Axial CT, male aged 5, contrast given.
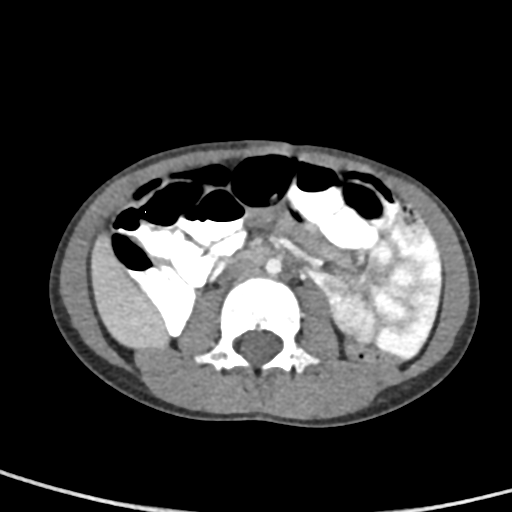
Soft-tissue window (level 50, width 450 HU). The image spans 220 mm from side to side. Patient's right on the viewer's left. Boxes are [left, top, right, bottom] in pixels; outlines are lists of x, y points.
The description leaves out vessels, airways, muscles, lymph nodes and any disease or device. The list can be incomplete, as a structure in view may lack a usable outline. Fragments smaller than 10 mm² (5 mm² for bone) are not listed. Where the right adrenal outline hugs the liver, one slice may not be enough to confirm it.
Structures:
- Liver: outline 103,232 107,234 114,260 158,313 166,332 165,348 130,348 117,341 106,329 95,302 92,282 94,244
- Small bowel: outline 261,152 292,153 330,166 372,172 399,192 424,219 439,249 442,279 433,327 411,359 402,359 380,347 355,341 340,333 330,319 322,294 302,269 302,265 307,264 325,272 330,265 285,237 252,231 213,283 204,291 197,291 172,265 174,232 171,229 145,223 134,231 108,228 109,221 121,206 144,199 164,184 187,181 227,188 235,163
- Large bowel: outline 143,226 165,229 172,233 170,265 196,295 189,318 177,337 169,335 159,310 112,251 109,236 111,232 133,233; outline 213,163 222,163 228,167 230,171 230,179 229,183 225,187 189,179 178,179 162,183 139,200 135,200 132,197 133,192 137,187 153,178 163,174; outline 350,341 361,346 383,352 397,359 399,361 399,364 395,365 386,362 352,361 347,356 345,350 345,345
- Pancreas: [248, 248, 262, 261]
- Bone: outline 250,278 279,282 294,296 300,315 299,327 293,340 297,348 317,360 315,363 306,364 300,371 294,364 288,370 277,366 264,368 283,349 284,342 271,330 260,328 258,323 253,329 236,336 231,343 233,350 247,365 230,368 222,366 217,369 210,362 196,360 197,357 210,353 220,342 224,302 237,285
- Body surface (skin): outline 221,141 260,141 342,150 413,177 441,200 460,226 471,250 478,279 479,303 471,339 456,365 440,382 409,403 377,417 339,426 306,427 264,421 200,420 173,415 125,395 79,359 58,328 49,295 53,259 69,222 97,188 129,166 167,150